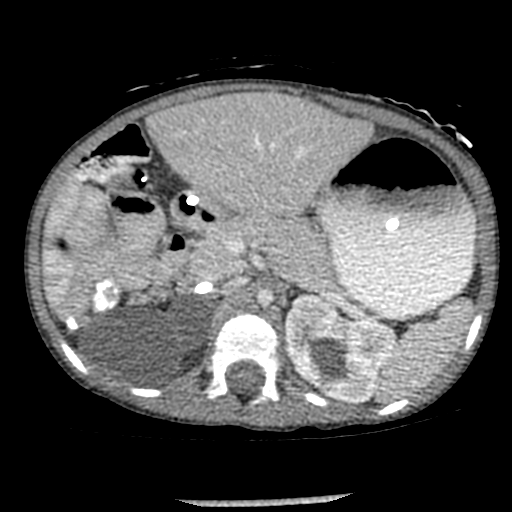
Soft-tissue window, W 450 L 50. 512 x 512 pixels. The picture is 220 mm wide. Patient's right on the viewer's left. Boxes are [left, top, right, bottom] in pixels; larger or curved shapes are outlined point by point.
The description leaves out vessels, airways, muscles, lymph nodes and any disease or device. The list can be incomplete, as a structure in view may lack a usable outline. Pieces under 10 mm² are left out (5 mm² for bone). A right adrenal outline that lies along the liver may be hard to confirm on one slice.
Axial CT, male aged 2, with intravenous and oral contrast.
On this slice:
| Label | Position |
|---|---|
| Small bowel | outline 139,165 147,168 153,194 162,202 169,225 196,242 186,260 194,281 185,294 167,303 121,306 82,321 73,313 53,313 44,294 41,242 44,221 58,184 69,175 101,186 119,174 130,173 |
| Large bowel | [57, 315, 79, 331]; [58, 236, 69, 251]; outline 131,121 139,124 147,139 152,153 150,161 136,163 129,171 117,173 100,184 92,179 78,179 71,173 71,167 88,149 |
| Right kidney | outline 187,296 217,299 211,333 165,386 151,389 125,384 93,371 78,352 77,339 83,322 122,308 166,309 |
| Liver | outline 239,92 292,95 351,118 370,120 374,132 331,173 301,213 274,219 244,215 184,179 162,156 145,125 146,117 152,112 |
| Duodenum | outline 182,191 188,196 197,196 199,198 199,202 202,205 216,212 219,216 218,222 209,226 194,226 176,217 172,212 171,203 175,196; [192, 281, 214, 294] |
| Stomach | outline 191,188 197,188 204,192 227,210 229,212 229,216 223,218 221,214 216,210 203,203 197,194 187,193 187,190; outline 389,135 406,135 420,140 447,162 469,195 477,224 474,269 465,288 433,309 400,321 387,319 368,309 341,287 332,270 322,228 309,215 314,199 330,177 362,148 |
| Pancreas | outline 238,217 293,220 318,229 324,238 337,287 306,290 297,286 270,267 256,238 244,234 231,235 225,241 225,248 234,257 234,266 228,276 206,279 194,275 189,258 202,237 212,227 |
| Vertebral canal | outline 242,359 249,359 257,362 261,365 265,372 265,379 261,390 251,397 245,397 235,392 227,384 224,375 227,366 233,362 |
| Left kidney | outline 303,294 325,301 344,318 377,321 395,332 395,345 384,361 368,399 348,402 334,398 307,384 296,374 287,352 286,316 294,301 |
| Spleen | outline 460,297 473,300 475,313 467,338 454,357 436,377 413,395 388,403 376,403 374,394 382,369 407,329 414,323 434,321 442,306 |
| Bone | outline 63,343 77,356 86,369 86,372 78,369 71,362 65,354 62,347; [132, 388, 159, 397]; outline 245,314 263,319 275,333 277,343 273,356 277,363 274,380 278,397 276,400 269,397 262,402 253,402 265,385 266,372 251,358 241,358 230,363 224,372 227,389 225,393 212,398 208,396 208,387 214,379 214,372 211,369 212,356 216,351 215,343 219,333 230,319; [305, 393, 326, 406]; [379, 399, 407, 414]; [466, 315, 481, 349] |
| Body surface (skin) | outline 228,76 272,77 382,96 450,130 469,147 487,180 497,215 497,292 487,329 472,360 455,383 423,410 386,423 332,430 263,432 230,426 180,424 134,412 88,390 60,366 44,343 26,294 24,244 34,199 54,164 76,141 132,103 181,84 |